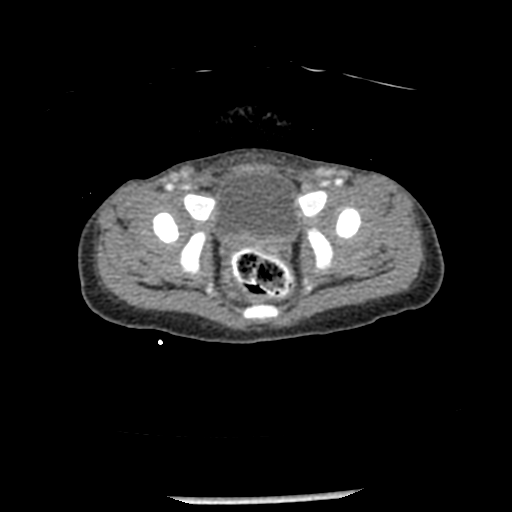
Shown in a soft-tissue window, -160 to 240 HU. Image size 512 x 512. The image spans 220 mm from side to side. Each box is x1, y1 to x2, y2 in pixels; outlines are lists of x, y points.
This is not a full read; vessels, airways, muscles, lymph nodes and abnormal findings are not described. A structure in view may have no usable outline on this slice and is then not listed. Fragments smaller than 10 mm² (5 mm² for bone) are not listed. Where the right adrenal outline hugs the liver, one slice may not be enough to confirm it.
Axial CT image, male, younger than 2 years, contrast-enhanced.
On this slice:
- Bladder: outline [245, 169, 269, 170, 284, 176, 293, 184, 300, 228, 292, 240, 278, 243, 246, 241, 234, 239, 219, 228, 217, 196, 220, 185, 227, 175]
- Rectum: outline [225, 246, 252, 246, 267, 250, 289, 262, 297, 277, 295, 294, 290, 299, 281, 302, 239, 301, 228, 297, 219, 280, 219, 254]
- Head of the right femur: x1=153 y1=212 x2=178 y2=243
- Head of the left femur: x1=335 y1=209 x2=359 y2=237
- Remaining bones: x1=181 y1=232 x2=204 y2=272; x1=184 y1=194 x2=214 y2=220; x1=244 y1=306 x2=277 y2=317; x1=298 y1=191 x2=326 y2=216; x1=308 y1=230 x2=332 y2=267
- Body surface (skin): outline [268, 143, 282, 150, 292, 148, 317, 160, 370, 170, 402, 186, 429, 217, 439, 242, 443, 273, 433, 296, 418, 307, 352, 329, 255, 343, 202, 341, 128, 327, 105, 319, 88, 304, 78, 275, 78, 244, 86, 222, 108, 196, 128, 182, 202, 156, 213, 148, 227, 152]